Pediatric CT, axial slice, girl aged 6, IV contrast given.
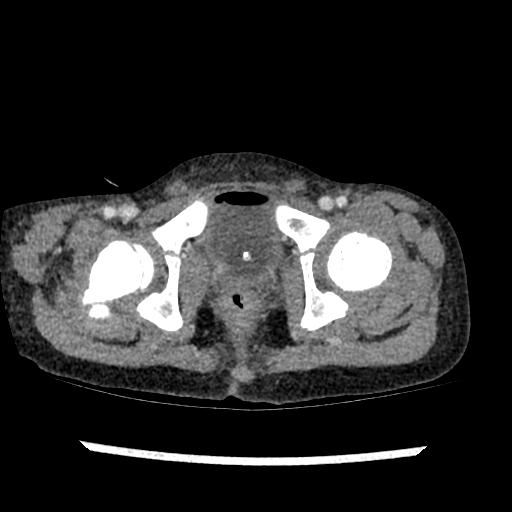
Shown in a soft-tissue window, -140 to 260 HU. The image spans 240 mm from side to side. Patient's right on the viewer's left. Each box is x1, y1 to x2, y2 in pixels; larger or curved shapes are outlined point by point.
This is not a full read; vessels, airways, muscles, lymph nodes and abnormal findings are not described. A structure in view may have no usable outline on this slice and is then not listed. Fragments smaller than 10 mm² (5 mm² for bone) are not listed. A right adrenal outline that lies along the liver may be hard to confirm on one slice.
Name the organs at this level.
Urinary bladder, rectum, right proximal femur and left proximal femur.
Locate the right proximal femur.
Outline [114, 240, 122, 240, 128, 244, 140, 244, 151, 257, 153, 274, 146, 288, 105, 301, 104, 303, 109, 308, 109, 316, 105, 319, 95, 319, 88, 314, 91, 305, 89, 303, 83, 305, 83, 294, 89, 287, 92, 265, 97, 260, 99, 253].
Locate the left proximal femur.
Outline [354, 232, 370, 234, 381, 240, 389, 250, 391, 264, 386, 278, 381, 283, 369, 289, 350, 292, 331, 278, 327, 264, 329, 256, 339, 240].
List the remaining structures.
- Urinary bladder: outline [235, 188, 261, 190, 274, 198, 280, 256, 271, 269, 259, 275, 242, 277, 225, 273, 211, 262, 205, 250, 204, 235, 210, 216, 208, 200, 217, 192]
- Rectum: x1=214 y1=286 x2=265 y2=339
- Other bones: outline [166, 255, 177, 256, 180, 261, 177, 304, 182, 324, 179, 328, 173, 331, 168, 331, 159, 327, 153, 322, 142, 317, 137, 310, 138, 304, 142, 300, 152, 293, 161, 293, 166, 287, 169, 273, 165, 258]; outline [197, 200, 202, 202, 207, 208, 206, 221, 203, 229, 197, 235, 186, 238, 182, 242, 178, 253, 175, 253, 172, 250, 164, 250, 152, 233]; outline [281, 205, 286, 205, 325, 220, 329, 224, 326, 232, 314, 248, 311, 247, 301, 252, 295, 240, 286, 235, 279, 228, 276, 218, 276, 210]; outline [311, 252, 314, 254, 312, 260, 312, 275, 316, 288, 322, 293, 333, 292, 348, 305, 344, 316, 334, 319, 314, 330, 309, 330, 300, 325, 304, 314, 306, 297, 300, 257]
- Skin surface: outline [225, 152, 268, 154, 334, 180, 393, 186, 436, 207, 457, 237, 466, 272, 470, 326, 465, 349, 456, 364, 436, 379, 394, 391, 289, 404, 261, 404, 183, 399, 101, 387, 51, 375, 28, 359, 16, 342, 1, 302, 1, 215, 15, 206, 33, 201, 142, 190, 190, 159]